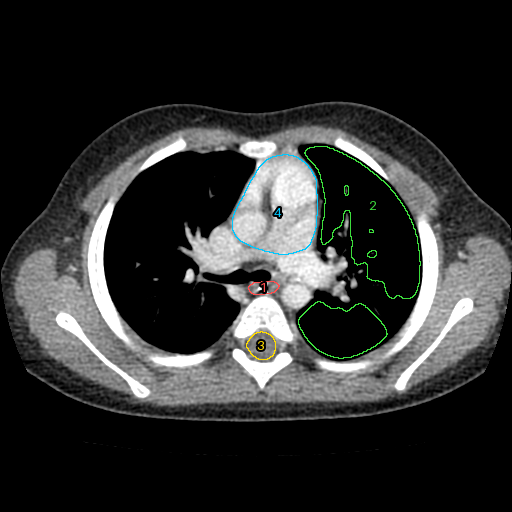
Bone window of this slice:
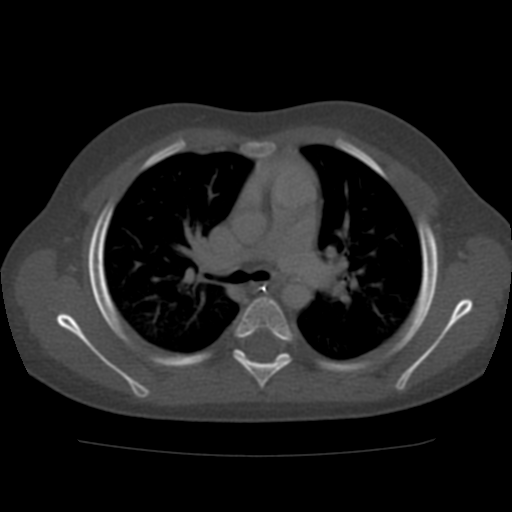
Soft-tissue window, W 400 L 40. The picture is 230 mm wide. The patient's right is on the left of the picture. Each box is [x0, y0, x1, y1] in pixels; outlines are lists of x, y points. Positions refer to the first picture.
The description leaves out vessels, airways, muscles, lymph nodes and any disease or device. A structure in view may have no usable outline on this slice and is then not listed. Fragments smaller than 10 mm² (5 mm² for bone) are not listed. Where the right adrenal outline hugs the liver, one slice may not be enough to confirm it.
Axial CT image, male aged 3, with intravenous and oral contrast.
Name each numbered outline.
1: esophagus
2: left lung
3: spinal canal
4: heart
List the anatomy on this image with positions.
Spinal canal at [246, 331, 275, 359]. The right lung is at outline 220,152 243,156 251,163 251,169 222,220 206,232 199,225 190,227 187,224 184,227 187,245 179,245 176,249 190,264 183,271 180,285 188,294 208,285 219,286 237,304 238,310 210,344 195,351 175,351 143,337 118,308 106,276 108,230 117,205 142,173 177,154. Left lung: outline 317,301 331,308 339,307 346,311 355,304 361,303 381,321 387,334 375,346 357,355 343,358 327,355 307,340 298,324 299,317; outline 314,146 333,148 360,162 383,180 404,206 415,229 420,261 419,283 412,297 389,297 381,281 367,278 364,262 354,263 348,210 343,214 341,225 333,231 332,238 322,244 324,193 318,170 304,153. The heart is at outline 282,154 296,156 308,165 316,179 317,194 316,227 311,242 305,249 288,254 252,247 240,241 232,230 234,211 256,170 266,159. The esophagus is at [248, 281, 279, 294]. Bones: outline 60,312 69,314 77,322 83,333 93,346 108,361 144,386 149,391 149,393 144,397 136,395 128,382 120,374 100,359 75,334 60,326 55,319; outline 109,202 113,205 103,241 103,273 107,292 121,329 129,342 118,336 102,316 95,302 88,274 87,254 90,238 100,214; outline 180,139 183,140 185,143 183,148 163,157 142,169 140,168 146,160 153,154; [152, 353, 209, 366]; outline 235,349 241,350 248,359 261,363 272,362 278,354 283,352 287,353 291,360 288,364 269,377 263,387 260,387 257,380 234,358 233,351; outline 263,296 271,298 278,305 292,334 291,340 286,341 277,338 266,327 259,327 250,335 243,338 235,335 235,329 241,321 241,317 246,308 255,299; [241, 142, 275, 157]; [320, 362, 368, 371]; outline 338,138 350,143 367,154 381,168 386,177 380,174 358,157 339,147 335,143; outline 421,218 429,226 437,246 438,275 436,289 429,311 420,327 406,344 389,353 403,337 406,328 410,325 410,319 420,295 423,277 423,256 419,231 419,222; outline 462,298 469,298 472,301 472,310 460,318 446,332 439,343 411,373 405,383 405,386 402,389 396,388 395,384 400,376 435,341 447,323 455,305. The skin surface is at outline 329,101 371,106 415,128 510,223 510,303 489,358 473,379 430,401 375,415 292,421 196,421 139,417 100,409 64,395 30,371 1,302 1,259 43,209 72,162 92,140 131,114 166,104 197,104 262,112.